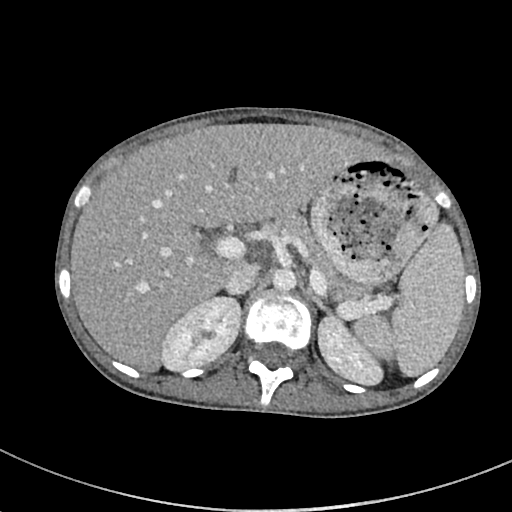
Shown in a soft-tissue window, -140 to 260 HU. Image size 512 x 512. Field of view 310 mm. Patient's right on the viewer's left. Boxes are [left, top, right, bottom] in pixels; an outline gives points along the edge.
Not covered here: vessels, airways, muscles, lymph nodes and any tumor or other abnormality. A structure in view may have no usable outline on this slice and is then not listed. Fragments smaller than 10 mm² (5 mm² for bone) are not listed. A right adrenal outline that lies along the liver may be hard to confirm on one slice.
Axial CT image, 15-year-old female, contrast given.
Structures:
Liver: outline 256,123 304,125 347,134 385,149 396,161 371,156 352,159 323,176 303,200 288,211 227,229 202,228 197,241 228,266 225,280 215,292 185,308 170,321 159,341 158,369 144,371 119,360 92,337 72,292 74,233 81,211 90,202 94,186 136,151 160,138 209,126. Right kidney at outline 223,296 233,298 240,307 239,330 233,343 223,353 202,365 178,371 168,369 162,362 161,346 170,327 191,308 211,298. Pancreas at outline 290,212 298,212 304,218 312,237 332,268 342,278 352,284 370,287 371,290 346,300 333,301 329,296 326,275 316,265 306,243 300,236 294,234 263,234 260,232 259,229 262,223. The spinal canal is at [263, 348, 285, 366]. Left adrenal gland at outline 308,287 324,305 328,306 332,310 334,314 333,315 330,315 323,311 310,299 306,292 306,289. Stomach: outline 363,158 380,160 404,171 439,209 434,227 401,269 392,278 369,285 350,281 337,271 315,238 310,223 310,201 318,183 337,168. Left kidney: outline 327,316 337,319 379,363 383,375 378,383 373,385 356,383 338,375 327,364 318,343 318,327 322,319. Spleen: outline 442,222 453,228 463,259 461,318 440,360 424,373 405,376 396,363 388,366 373,355 357,337 353,326 357,320 370,314 378,314 388,320 391,318 400,302 402,273. Bones: [60, 271, 69, 295]; [75, 187, 89, 204]; [114, 363, 137, 376]; [184, 368, 201, 377]; outline 287,297 303,304 309,313 310,325 307,342 301,347 292,348 280,341 257,341 252,338 246,331 246,320 251,306 259,299 268,305 290,305 291,303 286,299; outline 253,361 258,361 270,371 279,368 288,368 292,373 292,375 288,379 285,379 278,384 266,403 262,401 262,384 260,378 257,374 250,370 250,365; [345, 384, 362, 392]; [415, 370, 437, 387]; [436, 193, 449, 206]; [466, 276, 475, 301]. The skin surface is at outline 242,106 315,110 374,126 411,148 455,197 477,257 479,308 461,357 446,378 422,398 397,409 353,417 304,417 191,407 143,397 118,386 89,361 75,342 58,304 54,265 64,211 78,181 106,151 143,130 198,112.